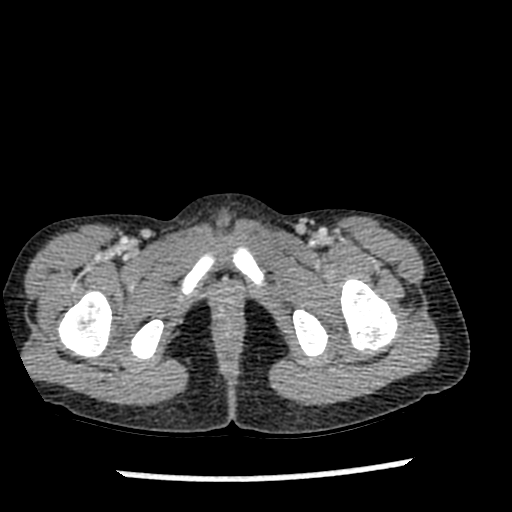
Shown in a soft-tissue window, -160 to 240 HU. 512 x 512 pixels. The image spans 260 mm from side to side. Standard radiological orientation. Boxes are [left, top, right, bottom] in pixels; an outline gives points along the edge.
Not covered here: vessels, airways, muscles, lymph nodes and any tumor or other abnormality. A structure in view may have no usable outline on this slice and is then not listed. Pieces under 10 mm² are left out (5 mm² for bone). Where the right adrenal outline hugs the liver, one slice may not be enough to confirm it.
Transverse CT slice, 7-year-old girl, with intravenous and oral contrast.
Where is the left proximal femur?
Outline 349,279 355,279 367,285 393,312 396,322 395,330 391,339 382,347 372,350 359,350 351,341 350,330 344,318 341,303 342,288.
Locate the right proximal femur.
At [59, 292, 111, 356].
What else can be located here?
- Other bones: [131, 319, 163, 359]; outline 206,255 209,256 213,260 213,262 198,280 192,290 187,294 184,293 182,288 186,276 197,262; outline 240,248 244,248 251,255 262,273 262,279 259,284 255,283 238,268 233,261 234,254; [293, 310, 327, 356]
- Skin surface: outline 224,193 250,196 283,212 359,210 390,216 412,227 439,260 465,321 469,359 460,380 441,392 387,415 340,429 300,435 268,434 238,428 200,433 142,431 87,419 46,399 20,355 2,298 8,274 28,240 46,226 68,218 98,214 164,218 199,198